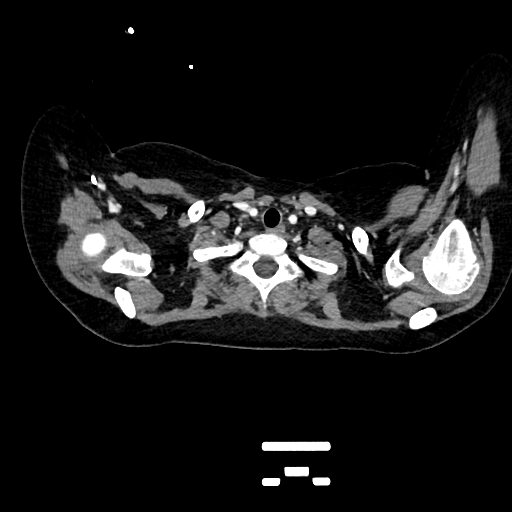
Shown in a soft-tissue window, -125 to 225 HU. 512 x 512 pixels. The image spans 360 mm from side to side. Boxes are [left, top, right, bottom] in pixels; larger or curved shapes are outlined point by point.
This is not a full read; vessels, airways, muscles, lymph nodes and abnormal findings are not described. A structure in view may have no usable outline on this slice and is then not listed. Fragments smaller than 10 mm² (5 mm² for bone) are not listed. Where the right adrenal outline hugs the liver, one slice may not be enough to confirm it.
Axial CT, 12 y, male, with contrast.
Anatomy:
- Spinal canal: [254, 257, 277, 278]
- Esophagus: [266, 223, 285, 233]
- Bones: [83, 234, 104, 254]; [102, 249, 151, 276]; outline 117,287 129,293 135,309 135,314 132,317 128,316 122,310 117,302 114,294 114,291; [188, 200, 204, 222]; outline 235,243 240,244 240,247 232,255 219,255 203,261 198,261 193,255 194,251 197,249 227,246; outline 260,235 273,235 283,240 285,242 285,247 282,252 278,254 280,256 285,254 299,270 296,276 292,279 277,283 268,292 265,300 262,298 258,288 251,281 245,276 235,272 231,267 247,251 253,254 256,253 250,245 250,240 with a hole 260,253 273,255 279,265 275,274 270,278 260,278 253,270 252,264; outline 300,255 332,263 337,268 332,274 318,271 307,265 300,258; [352, 227, 368, 253]; outline 398,250 399,263 409,272 412,273 413,277 395,286 388,281 386,275 386,264 392,255; [409, 307, 436, 328]; outline 454,220 458,220 463,224 469,238 471,250 475,256 473,262 477,264 478,268 467,288 459,293 444,293 433,286 427,279 423,269 423,261 425,257 431,254 443,231
- Skin surface: outline 490,53 510,59 511,68 511,276 486,314 437,345 409,353 362,349 245,349 199,343 143,347 120,345 83,326 50,292 36,270 22,225 21,172 30,132 39,117 53,106 67,105 78,110 114,148 163,142 188,148 260,176 307,182 357,166 423,162 436,140 462,76 478,58